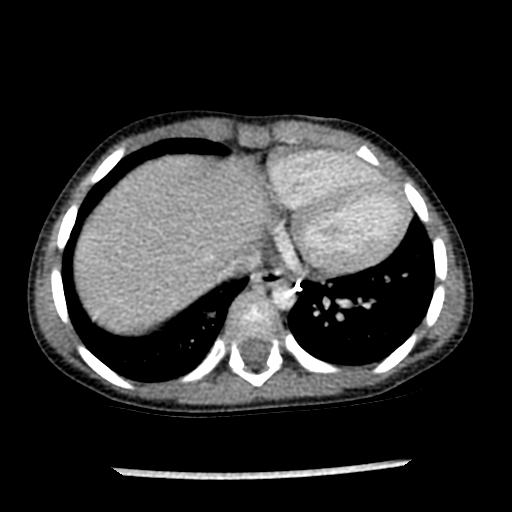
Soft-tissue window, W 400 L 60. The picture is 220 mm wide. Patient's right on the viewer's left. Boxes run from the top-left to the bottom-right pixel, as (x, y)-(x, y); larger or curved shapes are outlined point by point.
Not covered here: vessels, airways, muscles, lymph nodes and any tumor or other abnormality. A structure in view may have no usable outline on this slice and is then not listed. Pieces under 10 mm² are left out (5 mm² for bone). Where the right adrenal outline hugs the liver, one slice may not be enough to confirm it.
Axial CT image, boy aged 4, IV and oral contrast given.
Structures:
Vertebral canal: (241, 339)-(271, 367)
Right lung: outline (173, 138) (207, 140) (223, 146) (226, 151) (167, 152) (145, 159) (129, 169) (103, 194) (80, 222) (73, 243) (71, 278) (79, 304) (97, 328) (113, 336) (134, 339) (162, 332) (199, 300) (214, 292) (222, 292) (234, 282) (245, 282) (232, 297) (208, 350) (193, 368) (161, 381) (140, 381) (112, 369) (83, 342) (68, 311) (63, 265) (78, 213) (90, 191) (127, 156)
Left lung: outline (414, 219) (420, 223) (431, 245) (433, 280) (427, 308) (409, 335) (383, 357) (365, 363) (329, 361) (306, 350) (288, 322) (290, 312) (304, 290) (302, 284) (309, 282) (331, 289) (340, 280) (376, 267) (400, 246) with a hole (324, 294) (332, 298) (368, 295) (379, 301) (371, 310) (345, 310) (346, 319) (337, 322) (331, 313) (317, 318) (311, 315) (311, 304) (318, 303)
Heart: outline (315, 148) (343, 150) (400, 185) (409, 202) (409, 218) (399, 241) (383, 259) (331, 277) (311, 277) (292, 271) (278, 251) (266, 225) (270, 167) (278, 156)
Esophagus: (258, 268)-(286, 289)
Liver: outline (166, 155) (245, 156) (257, 163) (266, 194) (261, 261) (254, 270) (218, 282) (145, 333) (127, 335) (113, 332) (95, 322) (78, 292) (74, 275) (78, 239) (94, 209) (114, 186) (139, 166)
Bone: (51, 270)-(66, 321); (57, 205)-(76, 247); outline (80, 347) (87, 350) (118, 377) (129, 384) (130, 387) (122, 387) (112, 383) (101, 376) (82, 357) (79, 351); (91, 149)-(123, 182); outline (218, 340) (221, 340) (223, 342) (224, 352) (214, 366) (199, 378) (185, 381) (184, 378) (194, 371) (207, 358); outline (273, 340) (277, 341) (277, 348) (281, 358) (281, 363) (279, 367) (261, 385) (258, 386) (252, 384) (235, 372) (229, 364) (232, 345) (234, 343) (243, 362) (242, 369) (245, 372) (258, 375) (267, 371) (269, 369) (267, 360) (271, 349) (274, 345); (244, 305)-(263, 321); outline (288, 335) (291, 335) (296, 343) (306, 353) (313, 358) (331, 366) (335, 370) (330, 372) (317, 372) (305, 367) (296, 356) (287, 348) (285, 340); (356, 146)-(378, 165); outline (414, 335) (415, 340) (411, 348) (401, 360) (386, 371) (375, 371) (376, 368) (382, 362); (405, 183)-(428, 221); (427, 286)-(444, 325); (434, 238)-(447, 279)
Body surface (skin): outline (190, 110) (338, 118) (374, 131) (402, 152) (441, 201) (459, 234) (469, 263) (472, 312) (467, 329) (456, 347) (423, 373) (372, 397) (232, 415) (170, 414) (121, 403) (92, 391) (56, 367) (34, 336) (27, 304) (30, 263) (50, 210) (84, 160) (112, 134) (149, 116)